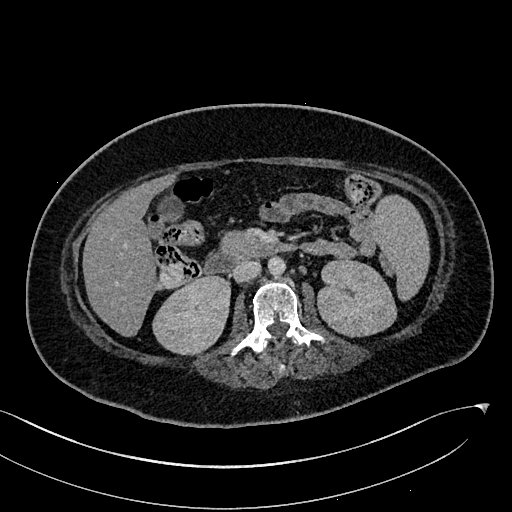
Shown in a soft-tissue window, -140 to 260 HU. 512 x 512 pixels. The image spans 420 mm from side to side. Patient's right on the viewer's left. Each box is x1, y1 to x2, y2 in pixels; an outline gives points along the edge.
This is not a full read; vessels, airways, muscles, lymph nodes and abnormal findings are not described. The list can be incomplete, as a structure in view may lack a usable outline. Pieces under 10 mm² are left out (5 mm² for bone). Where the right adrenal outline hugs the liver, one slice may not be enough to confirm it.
Axial CT, 15-year-old male, contrast given.
Structures:
- Liver: outline [173, 174, 177, 174, 176, 178, 151, 198, 142, 217, 155, 263, 154, 286, 137, 332, 125, 337, 113, 329, 90, 302, 83, 275, 86, 240, 95, 221, 115, 199, 142, 182]
- Small bowel: x1=147 y1=212 x2=163 y2=240; x1=172 y1=174 x2=215 y2=203; outline [291, 192, 330, 196, 361, 211, 373, 208, 374, 237, 377, 246, 373, 256, 335, 258, 328, 253, 318, 255, 299, 248, 302, 242, 314, 241, 319, 237, 335, 242, 343, 241, 356, 247, 358, 243, 349, 234, 349, 223, 341, 215, 305, 210, 295, 214, 286, 222, 271, 222, 260, 217, 258, 208, 263, 202, 267, 200, 276, 202, 283, 194]
- Right kidney: outline [206, 276, 219, 276, 230, 284, 227, 319, 219, 337, 208, 349, 200, 353, 184, 355, 167, 350, 157, 341, 152, 331, 155, 315, 172, 293]
- Large bowel: outline [189, 219, 194, 219, 201, 223, 205, 232, 204, 240, 195, 246, 178, 245, 176, 247, 199, 262, 202, 274, 181, 286, 156, 290, 155, 284, 159, 268, 154, 256, 154, 249, 159, 242, 160, 235, 166, 227]; x1=343 y1=173 x2=382 y2=209; outline [379, 251, 382, 252, 391, 264, 394, 271, 393, 276, 388, 275, 382, 269, 378, 258]
- Gallbladder: x1=157 y1=195 x2=184 y2=221
- Duodenum: outline [277, 243, 291, 244, 296, 246, 297, 248, 293, 251, 277, 253, 270, 257, 240, 262, 230, 273, 205, 274, 203, 271, 205, 261, 210, 256, 216, 253, 227, 252, 234, 254, 244, 254, 255, 249, 263, 249, 269, 247]
- Pancreas: x1=219 y1=230 x2=267 y2=253
- Vertebral canal: x1=267 y1=322 x2=289 y2=337
- Left kidney: outline [340, 259, 364, 263, 384, 279, 396, 306, 396, 317, 388, 327, 369, 335, 352, 337, 336, 331, 322, 318, 317, 306, 318, 292, 325, 285, 321, 275, 322, 269, 327, 263]
- Spleen: outline [389, 194, 402, 196, 413, 205, 427, 235, 429, 250, 427, 272, 418, 290, 407, 301, 403, 301, 398, 295, 394, 267, 380, 248, 375, 235, 378, 202, 383, 196]
- Bone: outline [272, 283, 284, 283, 291, 289, 296, 297, 297, 316, 300, 324, 308, 332, 317, 334, 322, 339, 311, 339, 309, 344, 294, 342, 292, 337, 286, 334, 290, 327, 289, 323, 275, 319, 265, 328, 270, 337, 264, 339, 266, 343, 260, 351, 245, 345, 232, 354, 234, 348, 254, 328, 253, 299, 257, 291, 266, 284]
- Body surface (skin): outline [255, 103, 311, 106, 374, 122, 418, 143, 454, 173, 479, 212, 493, 265, 491, 314, 477, 347, 457, 363, 351, 405, 306, 419, 267, 425, 202, 429, 154, 421, 91, 399, 64, 383, 40, 358, 26, 319, 26, 275, 30, 250, 38, 224, 56, 191, 94, 152, 145, 122, 193, 108]